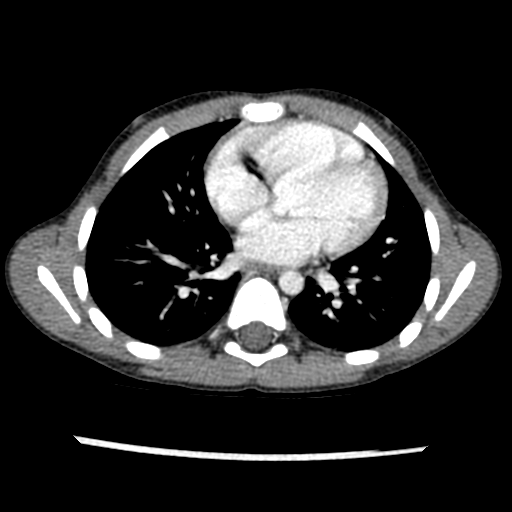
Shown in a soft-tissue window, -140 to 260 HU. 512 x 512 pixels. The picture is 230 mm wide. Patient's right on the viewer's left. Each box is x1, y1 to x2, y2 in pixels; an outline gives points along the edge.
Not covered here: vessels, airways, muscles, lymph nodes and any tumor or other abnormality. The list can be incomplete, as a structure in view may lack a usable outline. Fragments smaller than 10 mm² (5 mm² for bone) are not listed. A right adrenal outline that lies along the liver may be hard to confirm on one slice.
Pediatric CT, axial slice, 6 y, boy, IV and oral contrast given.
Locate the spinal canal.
At x1=240 y1=322 x2=271 y2=350.
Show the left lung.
Outline [384, 164, 401, 177, 423, 215, 430, 249, 425, 291, 410, 320, 386, 341, 354, 350, 325, 346, 298, 329, 288, 307, 309, 278, 331, 296, 326, 310, 330, 315, 342, 305, 344, 289, 351, 295, 356, 293, 358, 280, 355, 277, 339, 280, 331, 268, 335, 261, 366, 242, 385, 218, 389, 188].
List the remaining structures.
Right lung: outline [226, 120, 234, 120, 235, 123, 210, 149, 202, 169, 207, 200, 229, 235, 231, 249, 221, 258, 211, 254, 207, 267, 186, 263, 158, 250, 155, 255, 186, 271, 184, 279, 175, 286, 175, 293, 181, 299, 198, 291, 191, 285, 194, 280, 222, 281, 238, 275, 231, 300, 224, 313, 196, 337, 165, 345, 143, 341, 116, 326, 90, 292, 86, 254, 94, 222, 116, 184, 154, 147, 187, 130]
Heart: outline [280, 119, 310, 120, 335, 127, 360, 142, 378, 163, 386, 184, 384, 211, 372, 234, 355, 248, 312, 262, 270, 261, 246, 249, 216, 213, 208, 197, 206, 175, 219, 148, 246, 127]
Esophagus: x1=253 y1=261 x2=279 y2=274
Bones: outline [41, 265, 45, 267, 53, 276, 72, 309, 79, 317, 80, 320, 78, 323, 76, 323, 71, 318, 55, 296, 39, 280, 37, 269]; x1=73 y1=266 x2=87 y2=300; x1=78 y1=207 x2=95 y2=249; x1=88 y1=307 x2=111 y2=337; outline [160, 127, 164, 129, 168, 136, 150, 148, 135, 163, 123, 172, 122, 170, 131, 155]; x1=126 y1=341 x2=160 y2=359; outline [229, 342, 236, 343, 242, 351, 251, 354, 264, 354, 278, 344, 283, 345, 287, 351, 283, 355, 266, 360, 258, 366, 256, 366, 240, 357, 228, 353, 225, 350, 225, 346]; x1=228 y1=279 x2=285 y2=330; x1=242 y1=102 x2=282 y2=122; x1=346 y1=350 x2=378 y2=364; outline [360, 122, 364, 124, 383, 144, 392, 157, 392, 164, 387, 161, 369, 143, 353, 132]; x1=399 y1=321 x2=421 y2=347; x1=424 y1=278 x2=439 y2=310; x1=425 y1=210 x2=439 y2=249; outline [471, 261, 475, 263, 475, 268, 470, 282, 450, 306, 442, 318, 437, 320, 435, 318, 435, 315, 445, 303, 460, 272]
Skin surface: outline [294, 88, 340, 92, 386, 116, 417, 147, 447, 198, 491, 241, 500, 262, 499, 286, 486, 312, 468, 332, 415, 365, 356, 387, 312, 393, 201, 391, 122, 375, 57, 343, 20, 311, 1, 277, 1, 265, 6, 254, 22, 234, 57, 213, 76, 195, 106, 149, 129, 123, 156, 106, 197, 92, 266, 92]